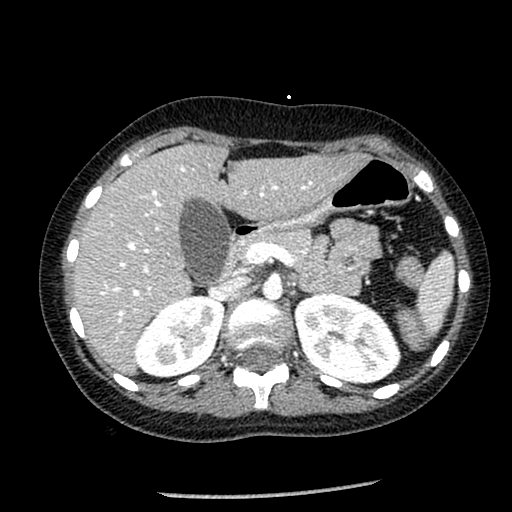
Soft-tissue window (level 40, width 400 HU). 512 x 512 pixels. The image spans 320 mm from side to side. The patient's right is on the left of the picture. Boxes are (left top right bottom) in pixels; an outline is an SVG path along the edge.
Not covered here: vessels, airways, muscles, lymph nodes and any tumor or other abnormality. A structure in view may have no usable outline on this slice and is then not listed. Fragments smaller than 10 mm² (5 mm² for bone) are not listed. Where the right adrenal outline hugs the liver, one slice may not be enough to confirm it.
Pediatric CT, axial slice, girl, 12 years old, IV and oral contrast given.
Structures:
| Structure | Location |
|---|---|
| Spinal canal | outline M256 342H263L269 344L276 348L280 353V358L278 361L269 369L263 372H252L244 367L238 361V356L240 352L247 346Z |
| Liver | outline M196 142L227 149L219 177L225 181L229 160L344 152L367 153L370 157L309 207L265 219H249L204 196L187 194L179 203L175 229L182 266L192 290L160 308L141 330L131 354L137 369L134 374L127 375L110 367L95 351L76 305L73 272L82 235L101 196L122 173L158 151Z |
| Gallbladder | outline M188 196L204 198L215 204L222 212L229 228L231 245L227 264L220 279L210 285H201L196 282L187 272L181 256L177 219L180 206Z |
| Spleen | outline M443 249L451 251L454 256V293L451 305L439 329L432 338H429L420 319L416 302L430 263Z |
| Stomach | outline M375 156L387 160L404 172L412 188V196L407 203L339 211L304 227L266 231L259 228L258 223L261 221L294 214L315 205Z |
| Pancreas | outline M297 228H308L310 231L309 252L304 259L300 261L294 259L290 253L279 244L268 241H257L251 243L246 248L240 261L236 260V254L240 246L259 233Z |
| Duodenum | outline M242 223H253L257 226L259 231L238 247L235 253L233 268L229 275L222 281L228 267L232 250L233 229L236 225Z |
| Small intestine | outline M338 217L354 218L377 227L380 231L382 255L361 282L359 292L355 295L331 291L305 292L300 288L295 266L309 256L314 238L319 234H326L331 221Z |
| Large intestine | outline M395 301L401 302L409 306L413 305L415 307L424 336L429 342V347L427 349L420 352H412L406 348L400 337L394 319L393 304Z; outline M403 253H408L417 257L423 266L424 272L419 283V287L416 291L403 285L394 274L396 264Z |
| Right kidney | outline M193 295L213 298L224 306L221 325L210 355L198 367L178 375L158 377L144 372L134 359V347L140 335L161 310Z |
| Left kidney | outline M324 293L351 298L383 318L400 352L397 365L388 375L371 383H355L327 375L308 360L300 344L293 311L305 298Z |
| Bones | (66 239 78 261); outline M72 308L76 309L81 320L84 329L83 337L78 334L72 325L70 319V311Z; (85 186 101 207); (113 373 138 391); (121 155 131 165); (178 374 199 386); outline M251 299L266 301L283 312L291 339V350L288 353L279 354L264 348L249 347L244 354H238L234 348V335L231 333L228 324L233 311L242 302Z; outline M282 364H285L287 366L288 376L284 382H277L272 385L267 396V405L265 407H255L256 400L253 390L247 386H239L233 380L234 370L237 367L246 369L250 372L262 376L272 370L277 365Z; (320 375 341 386); outline M391 384L398 385L399 387L396 392L385 398H379L374 396V392L376 390Z; (414 171 432 191); (431 341 448 365); (445 216 458 236); (458 270 469 291) |
| Skin surface | outline M194 96H231L277 104H343L373 110L408 130L456 182L477 218L485 242L490 276L489 304L483 328L472 350L451 378L421 407L387 425L337 437L261 435L217 443H186L114 423L77 386L49 336L40 307V254L52 214L79 172L124 128L154 108Z |